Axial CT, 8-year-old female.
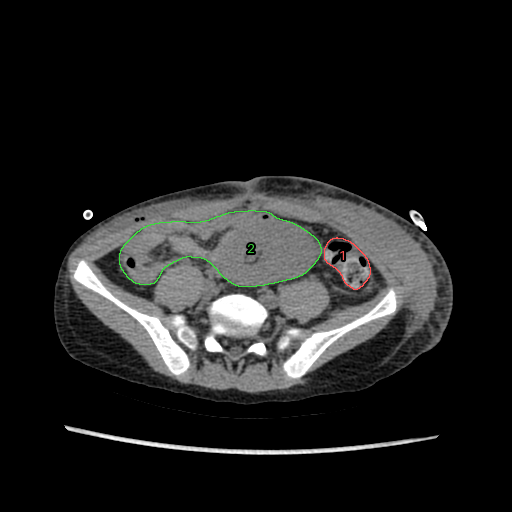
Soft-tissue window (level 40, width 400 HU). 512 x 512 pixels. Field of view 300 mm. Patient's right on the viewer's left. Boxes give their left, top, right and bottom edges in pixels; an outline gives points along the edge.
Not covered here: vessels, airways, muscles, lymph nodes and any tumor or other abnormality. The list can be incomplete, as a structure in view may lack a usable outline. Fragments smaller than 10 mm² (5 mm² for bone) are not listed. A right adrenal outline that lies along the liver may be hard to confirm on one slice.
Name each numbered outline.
1: large intestine
2: small intestine
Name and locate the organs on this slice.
- Small intestine: outline (248, 210) (269, 212) (309, 232) (320, 244) (318, 259) (302, 275) (256, 286) (231, 283) (200, 257) (187, 256) (174, 261) (150, 284) (133, 282) (120, 267) (121, 248) (147, 225) (171, 221) (199, 222) (228, 212); about 36.9 cm² on this slice
- Large intestine: left=324, top=237, right=370, bottom=289; about 5.5 cm² on this slice
- Skeleton: outline (81, 261) (86, 264) (112, 296) (129, 308) (141, 314) (156, 317) (159, 320) (162, 326) (168, 331) (171, 339) (187, 357) (189, 364) (185, 370) (178, 374) (174, 373) (164, 361) (148, 331) (136, 318) (107, 297) (84, 285) (74, 277) (78, 264); left=174, top=317, right=183, bottom=325; left=178, top=327, right=197, bottom=348; left=205, top=336, right=221, bottom=351; left=212, top=295, right=266, bottom=324; left=214, top=325, right=225, bottom=332; left=248, top=343, right=265, bottom=354; outline (391, 290) (394, 293) (396, 302) (395, 309) (392, 312) (370, 319) (346, 331) (328, 345) (301, 375) (297, 377) (288, 375) (284, 368) (284, 364) (298, 351) (308, 338) (315, 333) (328, 332) (341, 328) (363, 317) (368, 314)
- Outer skin contour: outline (263, 176) (299, 176) (337, 186) (386, 208) (424, 234) (443, 257) (453, 288) (451, 314) (441, 338) (392, 375) (364, 389) (253, 405) (210, 401) (133, 383) (81, 363) (64, 348) (54, 321) (54, 290) (66, 253) (86, 229) (157, 196) (216, 182)